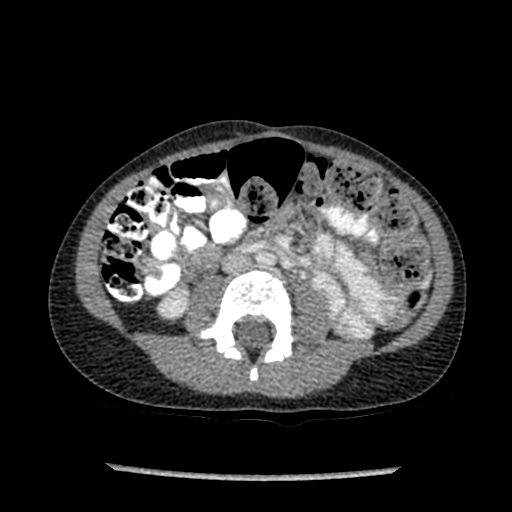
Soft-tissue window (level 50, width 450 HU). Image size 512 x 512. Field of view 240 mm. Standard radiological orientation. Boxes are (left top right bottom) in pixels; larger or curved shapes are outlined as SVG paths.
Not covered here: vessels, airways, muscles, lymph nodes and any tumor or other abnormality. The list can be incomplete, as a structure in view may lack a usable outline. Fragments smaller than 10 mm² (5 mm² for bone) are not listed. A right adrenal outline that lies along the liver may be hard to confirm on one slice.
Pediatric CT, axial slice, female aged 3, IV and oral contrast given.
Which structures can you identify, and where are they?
The large intestine is at outline M159 164H164L173 178L168 192V217L147 235L143 251L133 265V273L141 285L140 295L135 299L119 301L108 291L102 277L101 232L124 193Z; outline M266 136L295 140L310 151L347 160L380 173L386 184L397 190L415 211L416 229L426 236L431 246L430 276L396 287H382L373 259L374 247L381 236L376 215L368 211L351 216L340 200L328 191L298 198L266 221H248L230 200L226 151L235 142Z; (402 288 422 311). Small intestine at outline M217 145L223 149L227 205L247 227L271 222L296 203L322 194L331 195L351 219L370 215L378 229L370 249L373 277L380 290L398 291L401 312L398 323L377 329L360 339L340 336L330 319L328 299L311 286L307 270L299 264L287 269L279 255L270 250L231 251L199 281L177 283L157 297L146 295L137 265L155 230L165 228L170 221L173 208L171 194L176 178L169 160Z. The right kidney is at outline M178 287H185L188 291L185 309L183 313L179 316L173 319H165L157 313L156 308L164 296L173 289Z. Bones at outline M250 271L266 272L276 277L287 294L291 308L289 326L292 338L291 354L281 361L268 362L264 359L271 348L276 327L261 313L255 316L246 313L232 324L234 340L232 346L240 353L238 359L227 358L218 351L217 342L213 337L203 338L200 335L202 330L210 328L215 323L222 298L230 282Z. Skin surface at outline M220 120H244L273 129L317 126L341 132L390 158L418 180L439 203L454 229L463 255L466 303L455 354L443 375L428 390L408 401L356 411L268 413L170 409L117 397L89 381L66 358L50 323L48 291L56 254L76 214L106 178L133 158L179 132Z.